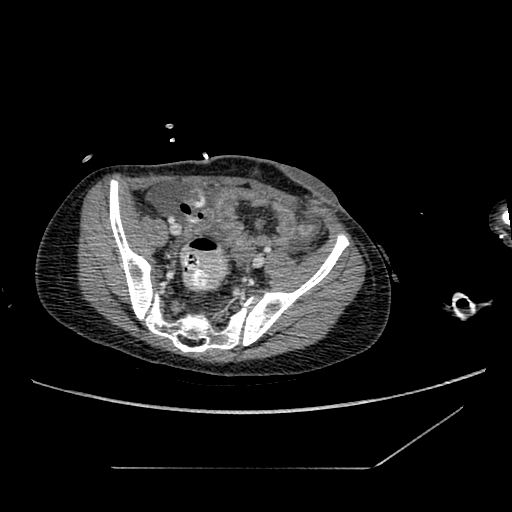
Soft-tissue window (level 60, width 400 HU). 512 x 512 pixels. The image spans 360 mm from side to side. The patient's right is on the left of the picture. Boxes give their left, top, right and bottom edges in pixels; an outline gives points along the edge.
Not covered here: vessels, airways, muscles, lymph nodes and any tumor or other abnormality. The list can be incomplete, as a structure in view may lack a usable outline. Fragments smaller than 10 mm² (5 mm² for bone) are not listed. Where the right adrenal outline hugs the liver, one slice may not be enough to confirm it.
CT, axial slice, female aged 15, contrast-enhanced.
Structures:
| Structure | Location |
|---|---|
| Small intestine | outline (227, 185) (254, 190) (288, 206) (298, 225) (313, 224) (315, 232) (309, 237) (295, 233) (288, 247) (269, 244) (257, 246) (244, 269) (237, 268) (231, 253) (208, 233) (197, 233) (182, 241) (183, 226) (177, 210) (180, 199) (189, 191) (201, 188) (211, 207) (216, 193) |
| Large intestine | left=179, top=236, right=228, bottom=292 |
| Bones | outline (112, 180) (115, 180) (118, 184) (120, 220) (128, 247) (150, 265) (152, 296) (150, 305) (142, 319) (136, 315) (132, 306) (121, 254) (109, 219) (110, 183); outline (339, 235) (345, 236) (348, 244) (326, 275) (297, 297) (256, 340) (247, 345) (242, 342) (245, 318) (235, 345) (228, 349) (209, 347) (197, 352) (182, 351) (170, 338) (154, 333) (146, 323) (157, 294) (164, 304) (163, 311) (160, 311) (161, 319) (169, 325) (155, 323) (153, 325) (155, 329) (172, 335) (182, 328) (183, 324) (179, 320) (188, 316) (199, 316) (208, 323) (203, 334) (209, 339) (207, 344) (222, 345) (223, 340) (219, 333) (223, 331) (223, 327) (231, 317) (245, 306) (249, 298) (253, 299) (244, 307) (246, 317) (266, 293) (290, 293) (300, 288) (321, 267) with a hole (192, 327) (203, 334) (201, 337) (207, 339) (202, 346) (190, 348) (176, 340) (177, 333) (185, 335) (184, 330); left=170, top=303, right=174, bottom=309; left=502, top=211, right=509, bottom=223 |
| Skin surface | outline (217, 155) (250, 156) (282, 162) (314, 176) (335, 193) (345, 210) (382, 248) (392, 276) (391, 300) (385, 326) (370, 347) (350, 359) (307, 373) (225, 378) (142, 361) (83, 337) (46, 310) (35, 282) (38, 248) (54, 213) (81, 180) (108, 166) (165, 164); left=490, top=206, right=510, bottom=240 |